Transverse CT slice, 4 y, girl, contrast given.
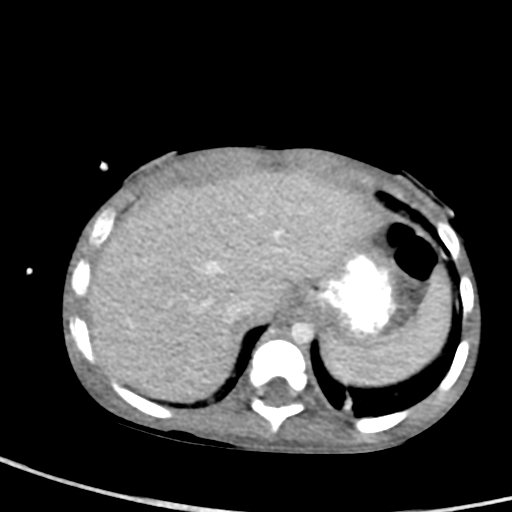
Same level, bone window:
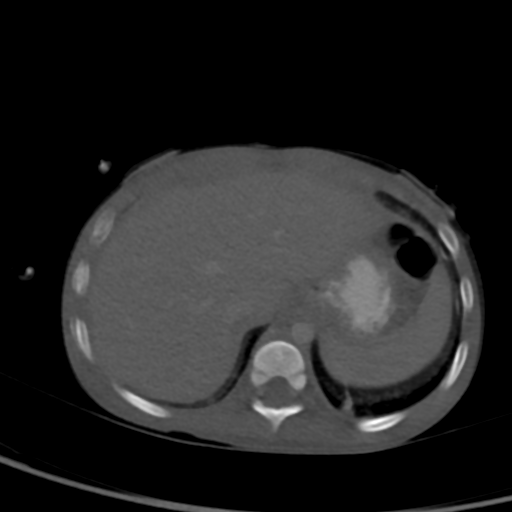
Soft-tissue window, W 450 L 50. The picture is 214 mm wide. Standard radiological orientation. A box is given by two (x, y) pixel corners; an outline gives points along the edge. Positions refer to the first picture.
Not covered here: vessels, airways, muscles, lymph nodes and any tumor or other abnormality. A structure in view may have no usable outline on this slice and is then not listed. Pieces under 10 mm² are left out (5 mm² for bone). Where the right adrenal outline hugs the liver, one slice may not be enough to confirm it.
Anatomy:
[{"structure": "liver", "location": ["outline (274, 170) (300, 172) (330, 182) (360, 198) (385, 219) (319, 275) (298, 282) (277, 309) (240, 319) (233, 327) (225, 377) (220, 386) (206, 397) (191, 402) (161, 399) (137, 391) (112, 376) (100, 362) (94, 348) (88, 304) (94, 269) (115, 232) (142, 208) (174, 188)"], "area": "71.3 cm²"},
{"structure": "right lung", "location": ["(239, 328)-(261, 370)"]},
{"structure": "spinal canal", "location": ["outline (276, 379) (286, 382) (291, 390) (291, 396) (289, 400) (281, 405) (271, 405) (267, 403) (262, 396) (262, 390) (265, 384) (271, 380)"]},
{"structure": "stomach", "location": ["outline (363, 245) (376, 251) (393, 268) (398, 286) (398, 307) (392, 322) (377, 337) (367, 341) (346, 341) (336, 336) (319, 318) (299, 307) (294, 298) (304, 282) (319, 278) (348, 251)"], "area": "11.8 cm²"},
{"structure": "left lung", "location": ["outline (315, 349) (321, 362) (321, 365) (329, 377) (342, 389) (343, 398) (341, 404) (338, 407) (335, 407) (329, 401) (323, 392) (314, 371) (312, 356) (313, 351)", "outline (456, 334) (458, 336) (458, 341) (447, 370) (435, 387) (422, 399) (408, 407) (380, 415) (357, 415) (355, 413) (354, 405) (356, 402) (361, 402) (364, 399) (377, 401) (380, 398) (378, 394) (374, 393) (375, 391) (382, 391) (384, 397) (396, 397) (402, 392) (402, 390) (407, 389) (422, 375) (426, 373) (434, 373) (436, 371) (436, 365) (442, 363) (446, 359) (452, 347) (453, 336)"], "area": "4.5 cm²"},
{"structure": "spleen", "location": ["outline (439, 263) (445, 268) (450, 284) (450, 321) (447, 335) (435, 357) (415, 373) (384, 385) (360, 387) (337, 379) (328, 369) (322, 354) (322, 334) (326, 332) (341, 342) (362, 344) (394, 331) (419, 306)"], "area": "12.2 cm²"},
{"structure": "large intestine", "location": ["outline (392, 218) (406, 220) (419, 228) (429, 237) (439, 252) (440, 258) (433, 267) (426, 283) (422, 286) (410, 283) (401, 275) (380, 242) (379, 232)"], "area": "4.7 cm²"},
{"structure": "bones", "location": ["(70, 318)-(93, 361)", "(72, 260)-(89, 294)", "(91, 211)-(113, 244)", "outline (114, 383) (120, 388) (125, 389) (164, 408) (170, 413) (170, 416) (157, 417) (143, 412) (125, 400) (114, 388)", "outline (277, 339) (293, 344) (303, 357) (305, 363) (303, 373) (306, 376) (306, 382) (300, 390) (295, 390) (288, 381) (280, 375) (270, 378) (259, 386) (254, 385) (251, 381) (250, 373) (253, 367) (252, 361) (254, 354) (263, 344)", "outline (255, 399) (261, 401) (266, 406) (276, 408) (292, 404) (300, 404) (303, 407) (297, 413) (286, 417) (274, 431) (272, 430) (270, 422) (252, 407) (252, 404)", "outline (402, 412) (407, 413) (400, 421) (391, 427) (381, 431) (363, 433) (358, 429) (356, 425) (360, 420) (363, 419) (377, 418)", "(438, 223)-(459, 258)", "(440, 341)-(468, 391)", "(460, 277)-(473, 314)"]},
{"structure": "skin surface", "location": ["outline (230, 145) (259, 145) (275, 151) (311, 147) (345, 154) (394, 175) (437, 202) (459, 234) (477, 282) (482, 328) (479, 351) (469, 381) (457, 400) (439, 419) (414, 437) (386, 449) (359, 453) (242, 450) (127, 421) (101, 406) (78, 380) (64, 342) (62, 294) (68, 262) (85, 224) (121, 181) (140, 167) (171, 152) (181, 155) (194, 149)"]}]